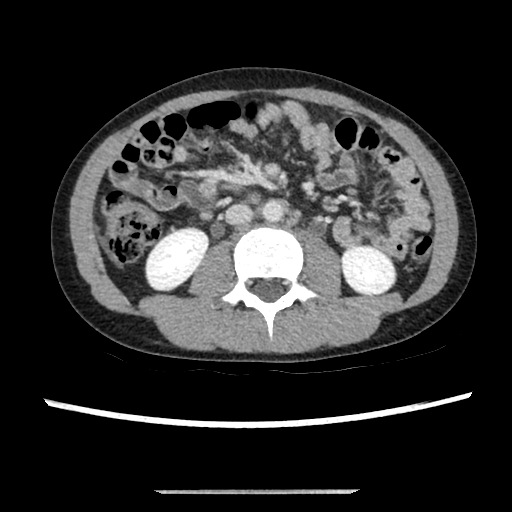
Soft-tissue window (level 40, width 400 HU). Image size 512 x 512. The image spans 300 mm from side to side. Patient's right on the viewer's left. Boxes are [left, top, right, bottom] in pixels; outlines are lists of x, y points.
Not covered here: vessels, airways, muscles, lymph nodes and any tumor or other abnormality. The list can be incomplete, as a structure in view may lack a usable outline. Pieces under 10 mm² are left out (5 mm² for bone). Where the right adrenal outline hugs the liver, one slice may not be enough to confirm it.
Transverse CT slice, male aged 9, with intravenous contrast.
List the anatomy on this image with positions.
| Structure | Location |
|---|---|
| Small bowel | outline 250,98 267,102 295,100 306,109 312,123 326,121 332,126 339,116 351,114 375,126 387,146 413,160 423,181 422,193 430,202 429,231 414,233 402,260 369,243 356,243 344,248 338,246 332,237 332,229 339,215 377,225 384,235 389,234 388,223 404,212 394,193 392,177 370,154 355,149 353,156 358,182 322,190 314,177 318,156 311,149 302,149 298,130 286,115 250,139 226,126 207,133 188,131 182,140 187,155 180,164 166,168 138,164 138,176 157,185 177,184 185,179 200,182 214,178 218,194 215,205 210,208 194,208 182,203 173,209 159,211 141,197 109,181 107,167 111,160 152,118 217,99 232,99 242,106; [264, 162, 281, 178]; area 62.8 cm² |
| Large bowel | outline 110,189 126,192 133,200 153,209 165,223 163,234 154,243 145,247 138,259 131,263 118,263 105,246 105,219 98,204 101,196; [410, 233, 433, 264]; area 13.6 cm² |
| Right kidney | outline 188,227 198,228 207,235 208,246 200,263 179,285 168,290 154,289 145,277 145,263 150,251 167,234; area 9.8 cm² |
| Left kidney | [341, 245, 396, 295]; area 7.6 cm² |
| Bone | outline 258,228 282,230 295,238 302,252 302,268 295,281 315,294 305,300 296,298 291,305 278,310 273,319 271,335 267,322 259,310 247,306 242,299 235,303 223,299 238,282 234,265 236,245 245,234 with a hole 259,276 284,277 292,282 292,287 276,301 266,303 250,293 243,284 247,278 |
| Body surface (skin) | outline 250,66 304,70 359,88 406,114 450,157 465,183 473,209 477,236 475,260 458,300 428,328 393,345 314,362 194,361 153,355 120,345 92,327 71,305 56,276 50,229 58,188 75,156 108,121 140,99 192,76 |